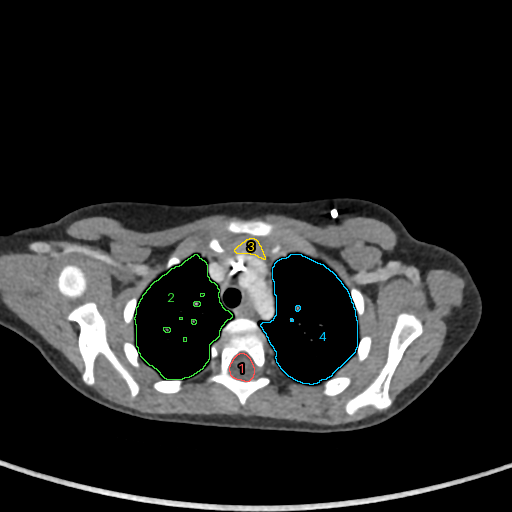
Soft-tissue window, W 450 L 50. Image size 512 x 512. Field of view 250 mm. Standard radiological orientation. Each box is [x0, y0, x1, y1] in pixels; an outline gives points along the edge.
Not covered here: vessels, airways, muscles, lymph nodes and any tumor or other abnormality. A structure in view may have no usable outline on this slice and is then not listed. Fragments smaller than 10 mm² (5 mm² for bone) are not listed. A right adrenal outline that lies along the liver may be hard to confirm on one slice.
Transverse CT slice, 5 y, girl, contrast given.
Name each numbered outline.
1: spinal canal
2: right lung
3: thymus
4: left lung
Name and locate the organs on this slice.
| Organ or tissue | Where |
|---|---|
| Spinal canal | outline 239,353 246,354 253,364 254,374 249,381 236,379 230,375 230,363 233,358 |
| Right lung | outline 194,254 206,262 207,275 219,289 219,301 232,317 209,345 209,359 202,369 182,379 166,379 138,352 134,319 136,307 154,281 |
| Left lung | outline 290,254 301,254 332,271 347,289 357,320 355,352 331,376 313,384 297,381 280,368 276,352 260,326 276,314 272,267 277,260 |
| Thymus | [234, 238, 265, 259] |
| Esophagus | [238, 301, 253, 316] |
| Skeleton | outline 67,267 76,268 83,276 85,284 83,290 77,295 68,295 62,292 60,289 59,278 63,270; outline 86,304 93,304 103,319 107,345 115,358 136,384 136,393 132,393 124,377 102,353 98,353 93,360 93,380 91,382 85,380 84,373 86,368 78,344 80,326 76,321 70,318 70,315 76,309; [124, 300, 135, 320]; [124, 344, 137, 364]; [155, 380, 179, 393]; outline 238,319 249,320 254,324 255,327 251,333 261,343 263,349 263,362 260,365 257,364 245,350 240,350 231,359 227,367 227,373 235,380 242,382 251,382 262,378 267,380 266,384 252,392 244,401 241,401 233,391 214,379 222,371 222,352 235,336 234,333 227,329 227,326; [230, 223, 269, 235]; [326, 378, 348, 395]; outline 402,314 415,318 421,326 421,332 406,347 391,375 387,392 389,398 388,405 385,407 377,407 373,404 367,404 351,413 348,412 346,409 347,404 364,392 376,380 385,366 388,358 390,339 398,318; [352, 291, 363, 312]; [358, 338, 370, 358] |
| Outer skin contour | outline 329,198 359,199 381,206 416,237 451,252 466,267 480,299 479,320 462,349 417,398 378,424 352,431 309,433 203,426 136,417 83,395 65,381 31,344 1,327 2,233 45,224 80,208 107,202 198,205 |